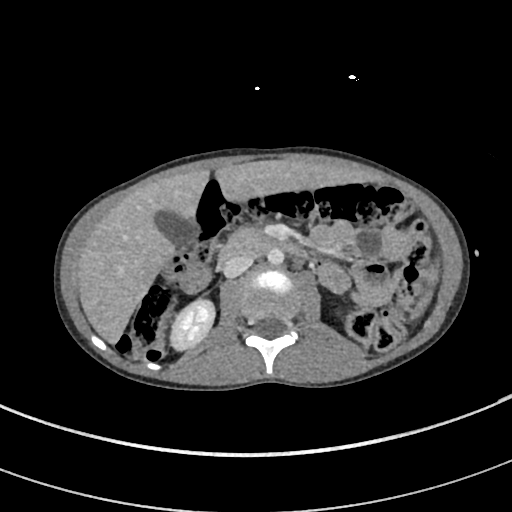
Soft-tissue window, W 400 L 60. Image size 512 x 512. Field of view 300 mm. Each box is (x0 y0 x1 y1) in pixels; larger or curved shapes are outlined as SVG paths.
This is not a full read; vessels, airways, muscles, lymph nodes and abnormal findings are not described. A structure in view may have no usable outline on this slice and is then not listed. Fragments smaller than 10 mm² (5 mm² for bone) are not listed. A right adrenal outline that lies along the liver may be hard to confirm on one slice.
Axial CT, boy aged 7, with contrast.
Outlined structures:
[{"structure": "liver", "location": ["outline M202 170H207L208 175L193 214L166 205L151 211L150 221L154 230L175 248L139 299L117 340H106L88 320L79 292L80 255L92 228L137 189L157 180Z", "outline M274 160L343 167L374 174L384 181H352L276 191L240 200L227 198L216 176L218 168Z"]},
{"structure": "gallbladder", "location": ["(152 207 196 245)"]},
{"structure": "spleen", "location": ["outline M437 257H439V268L431 298L423 312L419 316L411 319L410 315L412 311L426 291L427 274L431 264Z"]},
{"structure": "pancreas", "location": ["(228 226 273 243)"]},
{"structure": "duodenum", "location": ["outline M269 241L291 242L301 248L305 254L299 256L279 248H272L259 255L238 254L222 262L219 261V254L221 250L227 245H252Z"]},
{"structure": "small intestine", "location": ["outline M336 221L347 222L354 228L392 225L407 230L411 241L401 255L402 260L387 264L390 276L399 268L398 284L387 303L373 307L356 303L350 296L352 292L358 291L353 277L350 278L349 287L340 294L320 283L318 270L327 260L345 271L357 261L349 245L333 250L311 240L313 227L318 224L331 226Z"]},
{"structure": "large intestine", "location": ["outline M211 178L217 180L223 195L232 203L274 193L371 183L401 190L413 202L415 210L396 223L365 225L341 219L321 221L316 217L299 220L275 213L256 218L242 211L214 242L208 265L212 276L208 284L192 294L175 289L176 299L163 329V356L156 361L128 359L113 347L129 331L136 309L149 287L154 283L165 284L160 270L169 258L177 251L192 249L198 234L195 223L198 201Z", "(313 258 325 266)", "outline M416 218H421L427 223V232L431 239V247L423 271L422 288L410 305L399 309V318L407 329L406 336L391 349L379 352L371 345L348 334L344 328V321L350 314L361 309L367 308L377 312L385 308L392 309L396 305V291L401 282V270L405 264L403 256L413 240L409 228Z"]},
{"structure": "right kidney", "location": ["(170 299 215 350)"]},
{"structure": "bones", "location": ["(92 336 105 349)", "(148 363 159 369)", "outline M293 331L297 335L296 339L292 344L282 348L276 354L273 359L272 370L270 373H268L266 370V363L261 352L257 348L249 346L245 342L246 338L251 335H255L270 341L286 334L290 335Z", "(257 274 289 291)"]},
{"structure": "skin surface", "location": ["outline M288 146L331 148L373 160L425 187L453 214L469 249V279L455 319L431 346L392 369L345 385L300 387L260 383L220 391H189L157 387L124 377L94 359L76 342L56 305L54 259L65 228L87 203L114 186L183 156L228 148Z"]}]